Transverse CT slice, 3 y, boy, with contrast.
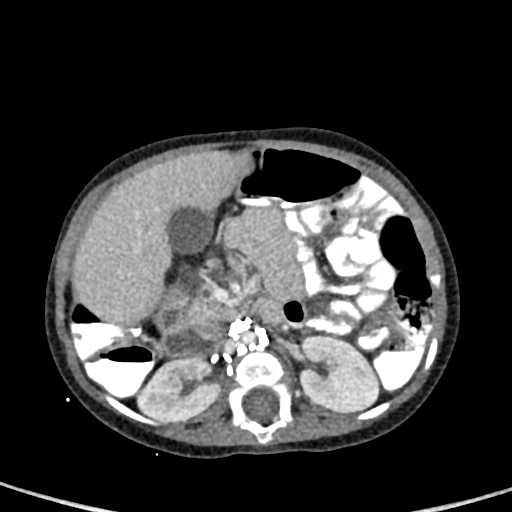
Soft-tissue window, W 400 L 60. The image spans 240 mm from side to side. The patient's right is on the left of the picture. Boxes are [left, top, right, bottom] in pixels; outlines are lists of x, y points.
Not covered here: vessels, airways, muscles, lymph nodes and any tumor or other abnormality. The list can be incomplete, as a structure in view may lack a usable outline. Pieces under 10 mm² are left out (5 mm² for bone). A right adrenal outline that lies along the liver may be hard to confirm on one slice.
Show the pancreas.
Outline 194,298 199,299 216,313 218,318 218,327 216,330 213,331 206,329 200,325 192,323 189,320 188,309.
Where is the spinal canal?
Outline 257,389 263,389 273,393 278,400 278,408 274,417 265,422 254,419 247,413 245,409 246,397.
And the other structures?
- Large intestine: outline 76,302 108,322 143,328 140,339 156,352 157,358 153,368 131,397 114,397 85,375 69,330 69,314; outline 262,145 300,148 334,156 357,166 362,175 353,186 301,207 277,209 240,204 235,199 235,192 250,168 250,150; outline 394,214 410,217 423,247 436,304 436,318 411,378 403,387 387,391 380,384 370,353 363,352 353,338 392,296 397,271 381,255 378,238 384,222
- Liver: outline 218,150 244,150 248,156 248,167 213,215 194,203 181,204 168,215 164,233 171,258 163,275 161,293 152,309 138,321 119,323 78,300 73,287 76,252 103,201 129,178 147,168 183,156
- Right kidney: outline 190,357 200,357 209,364 211,373 200,384 216,383 220,386 219,394 213,403 199,414 176,422 161,422 144,414 138,407 137,397 152,376 165,363
- Duodenum: outline 171,285 180,285 189,290 190,299 185,313 186,319 194,326 206,330 219,339 217,349 209,356 185,355 173,358 166,353 162,344 162,336 154,323 154,315 162,295; outline 262,297 275,300 279,304 279,312 282,319 277,323 264,323 261,319 260,314 256,311 252,311 254,304 258,299
- Gallbladder: outline 187,205 196,206 202,209 208,215 211,223 209,240 203,247 192,254 174,251 170,247 166,235 166,227 171,214 179,207
- Small intestine: outline 364,176 385,188 406,212 389,214 377,235 379,254 395,271 389,297 348,335 295,328 284,319 280,302 266,291 262,278 248,258 238,250 225,247 225,227 248,208 287,211 325,202 353,188
- Left kidney: outline 311,336 343,340 365,357 378,383 378,396 369,407 355,412 337,412 318,404 303,391 299,379 303,370 311,370 323,378 328,375 328,371 310,361 302,349 302,341
- Skeleton: outline 107,397 114,399 136,414 150,420 153,423 140,421 122,413 108,401; outline 263,352 272,355 281,366 283,372 275,383 283,384 289,394 289,414 291,417 291,420 287,421 284,426 276,428 271,433 271,438 264,443 260,442 258,437 248,429 234,424 234,415 229,401 230,393 241,387 236,379 238,364 252,353 with a hole 258,384 270,385 280,396 280,419 266,428 254,421 246,421 240,405 241,397 245,392; [359, 403, 388, 419]; [425, 339, 437, 368]
- Outer skin contour: outline 288,127 322,128 363,142 388,159 429,205 446,236 457,274 459,323 449,360 434,388 408,418 388,432 357,445 330,451 238,455 218,459 181,457 141,445 105,425 80,403 62,378 50,351 45,328 45,292 64,218 95,174 135,148 187,134